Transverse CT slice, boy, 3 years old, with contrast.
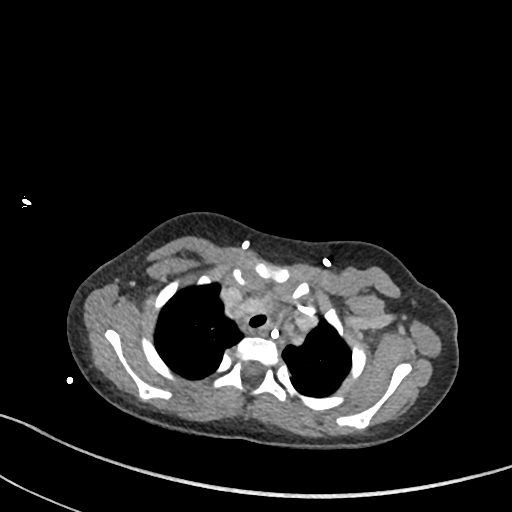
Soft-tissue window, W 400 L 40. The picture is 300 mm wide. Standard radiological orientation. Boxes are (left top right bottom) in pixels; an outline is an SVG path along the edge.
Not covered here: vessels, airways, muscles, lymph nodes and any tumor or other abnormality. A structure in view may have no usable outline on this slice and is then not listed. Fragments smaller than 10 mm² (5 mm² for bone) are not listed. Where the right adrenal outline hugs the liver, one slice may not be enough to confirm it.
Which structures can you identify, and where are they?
Right lung: outline M210 284L219 287L217 298L223 307V316L235 325L241 338L223 350L219 364L210 373L198 379H190L176 372L160 356L156 348V329L160 313L171 298L181 290Z; 19.1 cm². Spinal canal at outline M247 360H256L261 362L266 369L265 376L262 382L254 390L244 387L241 382L240 369L242 364Z. Esophagus: outline M270 322H276L287 328L289 331V337L285 342L281 343L273 341L259 335L258 331Z; 1.7 cm². Left lung at outline M321 321H325L349 349L351 363L339 384L330 393L319 397L305 395L293 385L292 372L282 355L289 346L300 348L306 341V337L320 325Z; 11.5 cm². Bones at outline M109 330H112L118 335L121 347V354L129 369L139 379L149 386L168 392V397L144 398L140 395L136 382L121 361L114 347L106 336V333Z; outline M144 340L151 344L167 368L169 376H165L159 373L150 364L144 352L142 343Z; (156 283 176 306); (198 276 208 283); outline M236 365L239 366V376L241 385L239 387L234 385L217 386L215 384L216 381L229 373Z; (220 356 230 370); (234 270 242 282); outline M246 338H260L271 341L274 344L277 353L276 361L274 363H263L257 359H244L238 350V346Z; (256 264 288 281); outline M269 371L271 372L275 382L285 392V397L283 399H279L268 391L256 393V390L261 385L266 374Z; outline M282 367L286 369L289 382L292 388L298 394L307 398H339V403L326 409H314L310 407L298 395H291L287 388L280 381L278 378V371Z; (294 284 307 297); (326 310 342 333); outline M401 364H408L410 366L409 372L402 378L391 394L379 406L364 427L342 425L338 422L339 418L359 414L374 406L386 393L395 369Z; outline M356 348L360 350L365 357L363 368L357 376H355L352 371V354Z. Skin surface at outline M192 212L221 214L278 236L308 241H361L391 253L418 280L437 293L455 316L458 365L444 397L420 422L395 439L351 449H291L267 447L239 439H209L147 423L113 406L90 385L76 365L66 326L70 303L80 285L103 264L163 222Z.